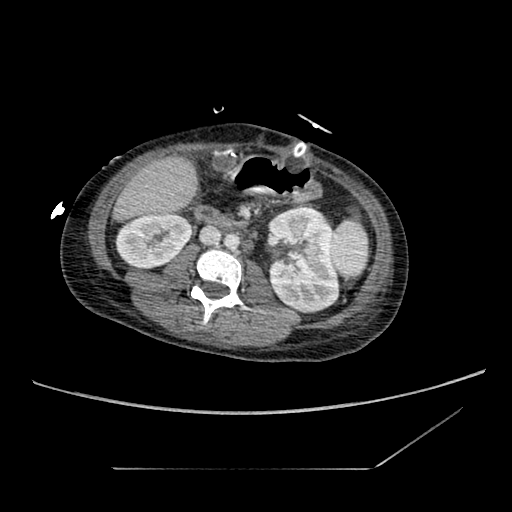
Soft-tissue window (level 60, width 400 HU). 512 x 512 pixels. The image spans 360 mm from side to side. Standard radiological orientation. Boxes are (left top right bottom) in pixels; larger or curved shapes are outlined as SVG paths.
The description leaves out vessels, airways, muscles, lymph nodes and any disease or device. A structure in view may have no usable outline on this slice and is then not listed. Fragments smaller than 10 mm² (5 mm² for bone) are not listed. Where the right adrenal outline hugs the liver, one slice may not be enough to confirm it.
Axial CT, 15 y, girl, contrast-enhanced.
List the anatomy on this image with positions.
| Structure | Location |
|---|---|
| Liver | outline M171 155L183 156L195 169L197 186L191 201L179 209L147 213L124 220L114 219L112 216L114 205L129 181L152 163Z |
| Right kidney | outline M159 214H175L185 218L191 226V235L188 240L175 256L154 267L139 268L126 262L119 255L116 247V237L121 227L130 221Z |
| Duodenum | outline M197 204L209 206L216 209L221 215L229 220L234 225V227L225 228L201 221L196 217L194 213V209Z |
| Small intestine | (212 149 239 172); outline M314 181H318L321 185L322 193L320 197L302 203H289V201L294 196L304 192Z |
| Stomach | outline M292 151L304 155L312 168V180L304 190L286 197H276L258 192L234 195L228 191L226 184L229 177L247 156L252 154L276 156Z |
| Left kidney | outline M298 207L313 208L331 227L329 250L338 292L330 305L317 311H304L287 305L279 298L269 278V270L274 262L280 260L292 265L297 255L293 245L281 241L271 233L270 222L282 212Z |
| Spleen | (331 213 368 281) |
| Skeleton | outline M212 250L225 252L239 262L241 275L235 292L241 304L236 303L231 307L220 306L216 308L210 314L207 321L204 322L205 311L203 304L198 299L191 296L193 287L197 286L210 300H218L230 293V288L226 284L222 283L220 280L205 279L198 271L197 265L199 259L203 254Z |
| Outer skin contour | outline M219 122L254 124L313 143L356 165L380 186L391 201L405 234L407 281L389 325L361 349L328 361L276 362L197 351L160 341L98 315L85 307L68 287L62 272L60 244L67 218L85 184L111 160L144 142Z |